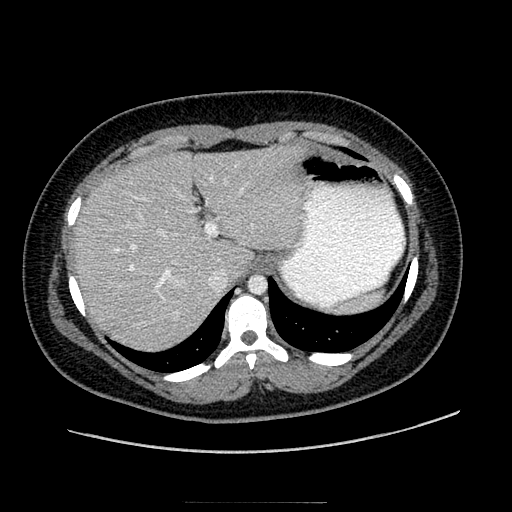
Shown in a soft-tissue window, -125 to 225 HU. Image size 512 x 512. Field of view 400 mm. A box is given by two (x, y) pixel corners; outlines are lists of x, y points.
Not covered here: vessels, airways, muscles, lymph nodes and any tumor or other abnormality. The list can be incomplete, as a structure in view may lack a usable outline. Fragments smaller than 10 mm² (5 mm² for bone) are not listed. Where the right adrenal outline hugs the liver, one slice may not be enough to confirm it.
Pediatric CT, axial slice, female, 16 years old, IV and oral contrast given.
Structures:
Liver: outline (276, 145) (297, 146) (303, 150) (297, 163) (301, 211) (295, 241) (284, 249) (252, 249) (245, 274) (219, 298) (198, 326) (174, 345) (159, 351) (142, 351) (109, 337) (86, 305) (75, 259) (77, 223) (91, 191) (120, 170) (173, 152) (237, 151); 202.7 cm²
Right lung: outline (225, 296) (229, 298) (223, 311) (223, 326) (219, 340) (214, 349) (204, 359) (194, 365) (176, 371) (157, 371) (139, 365) (116, 348) (119, 345) (147, 354) (171, 350) (187, 340) (202, 325); 15.6 cm²
Spinal canal: (241, 331)-(256, 344)
Esophagus: (254, 258)-(271, 270); 1.2 cm²
Left lung: outline (269, 280) (272, 280) (292, 303) (336, 317) (358, 316) (375, 310) (382, 306) (400, 285) (403, 292) (389, 318) (361, 343) (343, 351) (313, 351) (289, 343) (278, 332) (270, 312); 27.1 cm²
Stomach: outline (311, 155) (364, 164) (377, 170) (393, 196) (406, 237) (404, 249) (383, 285) (326, 308) (316, 307) (292, 294) (283, 283) (276, 263) (298, 242) (307, 185) (300, 171) (300, 162); 83.5 cm²
Spleen: outline (382, 289) (384, 290) (382, 297) (367, 309) (357, 312) (340, 312) (335, 310) (335, 308) (339, 306); 3.4 cm²
Bones: outline (78, 198) (80, 199) (80, 208) (74, 222) (70, 224) (67, 218) (68, 212) (71, 205); outline (71, 277) (73, 277) (76, 281) (79, 288) (84, 304) (83, 313) (78, 309) (72, 298) (69, 287) (69, 281); outline (197, 365) (207, 366) (208, 368) (199, 375) (184, 381) (176, 382) (166, 379) (166, 376) (186, 370); outline (242, 296) (250, 296) (264, 307) (266, 314) (265, 335) (285, 351) (287, 355) (285, 361) (279, 360) (265, 350) (258, 348) (254, 350) (239, 350) (219, 367) (216, 367) (216, 359) (231, 340) (228, 329) (228, 312) (231, 305) with a hole (248, 329) (253, 330) (258, 335) (258, 338) (250, 346) (247, 346) (240, 339) (241, 334); (246, 353)-(256, 368); (311, 353)-(350, 366); outline (395, 176) (400, 177) (407, 184) (411, 193) (410, 203) (408, 203) (404, 199) (401, 192) (398, 189) (394, 181); outline (415, 258) (417, 261) (417, 275) (413, 288) (407, 299) (405, 299) (405, 289) (408, 273) (412, 261)
Skin surface: outline (246, 90) (307, 90) (354, 100) (388, 118) (426, 154) (445, 182) (455, 205) (463, 252) (459, 295) (443, 339) (428, 361) (397, 385) (350, 405) (301, 417) (229, 424) (183, 421) (86, 391) (64, 377) (47, 359) (34, 337) (26, 313) (22, 289) (24, 241) (44, 187) (82, 138) (121, 112) (170, 98)